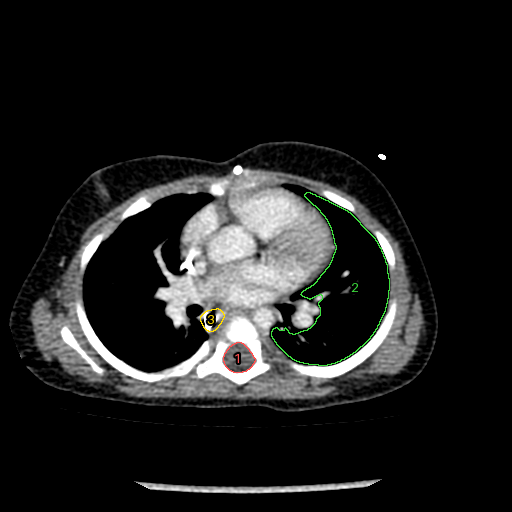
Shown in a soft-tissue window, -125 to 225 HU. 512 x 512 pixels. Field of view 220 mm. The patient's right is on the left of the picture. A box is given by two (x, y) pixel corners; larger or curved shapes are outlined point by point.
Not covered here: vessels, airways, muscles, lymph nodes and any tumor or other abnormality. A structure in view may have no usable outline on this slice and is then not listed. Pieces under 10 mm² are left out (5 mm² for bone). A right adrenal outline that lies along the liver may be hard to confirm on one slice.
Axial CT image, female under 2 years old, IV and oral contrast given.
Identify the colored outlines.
1: vertebral canal
2: left lung
3: esophagus
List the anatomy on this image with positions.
- Right lung: outline (177, 194) (207, 194) (210, 198) (185, 220) (179, 230) (179, 265) (176, 271) (171, 271) (164, 261) (162, 242) (152, 250) (164, 281) (155, 287) (151, 298) (163, 304) (163, 315) (175, 331) (182, 329) (186, 337) (195, 321) (205, 338) (184, 359) (147, 370) (113, 353) (98, 336) (86, 310) (84, 277) (97, 250) (124, 221)
- Right nipple area: (91, 169)-(110, 205)
- Heart: outline (268, 186) (289, 191) (312, 206) (329, 226) (333, 251) (307, 282) (289, 294) (255, 308) (227, 305) (203, 293) (190, 279) (181, 254) (184, 229) (196, 213) (213, 202) (236, 192)
- Esophagus: (200, 308)-(224, 331)
- Vertebral canal: (223, 342)-(255, 372)
- Left lung: outline (306, 192) (347, 210) (360, 222) (381, 248) (389, 278) (385, 311) (373, 334) (355, 352) (327, 365) (292, 359) (271, 336) (275, 327) (280, 330) (285, 327) (293, 334) (306, 330) (320, 314) (318, 302) (322, 296) (309, 299) (300, 294) (329, 265) (336, 246) (327, 220) (304, 196)
- Bone: outline (64, 327) (66, 327) (69, 330) (79, 347) (101, 369) (101, 372) (94, 370) (91, 364) (76, 349) (64, 341) (61, 334) (61, 331); outline (78, 305) (84, 313) (91, 329) (102, 345) (117, 359) (134, 370) (144, 374) (158, 375) (170, 373) (176, 367) (189, 360) (205, 342) (208, 343) (208, 351) (186, 373) (182, 375) (169, 375) (154, 381) (135, 378) (113, 366) (90, 343) (82, 329) (78, 317); (82, 235)-(102, 265); (123, 197)-(149, 217); outline (238, 318) (244, 318) (255, 329) (257, 334) (256, 339) (260, 344) (261, 361) (264, 364) (267, 364) (268, 368) (243, 383) (237, 383) (218, 372) (208, 373) (199, 377) (197, 367) (214, 354) (216, 346) (221, 341) (227, 344) (221, 359) (222, 363) (229, 371) (234, 373) (245, 372) (257, 361) (252, 351) (245, 343) (241, 341) (232, 341) (227, 336) (231, 323); (211, 184)-(223, 194); outline (393, 304) (395, 305) (395, 312) (392, 323) (385, 337) (367, 357) (352, 368) (331, 377) (318, 377) (302, 373) (294, 367) (294, 365) (303, 367) (326, 367) (333, 366) (347, 360) (362, 349) (373, 338) (384, 322); (324, 191)-(353, 210); (376, 232)-(394, 265)
- Body surface (skin): outline (277, 141) (318, 144) (353, 157) (381, 181) (399, 208) (423, 260) (437, 312) (433, 349) (424, 367) (412, 380) (394, 391) (365, 401) (306, 412) (282, 412) (251, 407) (153, 407) (100, 400) (57, 389) (30, 370) (13, 334) (12, 308) (58, 213) (84, 180) (106, 166) (133, 158) (177, 155) (223, 159) (251, 147)